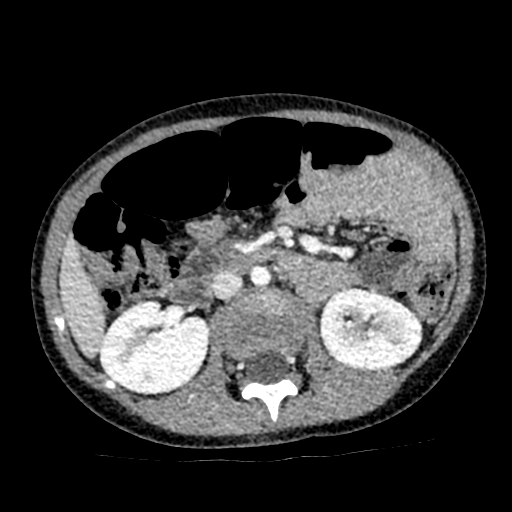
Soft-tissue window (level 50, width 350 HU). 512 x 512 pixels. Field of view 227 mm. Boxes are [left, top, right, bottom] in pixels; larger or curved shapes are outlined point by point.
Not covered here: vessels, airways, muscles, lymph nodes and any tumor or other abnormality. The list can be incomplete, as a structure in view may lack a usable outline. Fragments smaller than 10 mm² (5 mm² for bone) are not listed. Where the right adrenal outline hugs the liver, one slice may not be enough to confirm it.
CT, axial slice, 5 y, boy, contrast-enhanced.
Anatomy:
Spinal canal: outline 268,351 276,351 282,354 287,360 288,369 285,375 280,380 274,383 263,384 255,382 251,380 246,374 247,363 250,359 258,354
Liver: outline 70,238 104,321 101,341 93,358 85,355 77,345 68,325 60,296 61,261 66,241
Duodenum: outline 212,243 232,246 242,252 269,247 276,252 276,255 270,260 253,263 243,271 219,269 213,277 211,297 205,303 183,304 172,301 170,292 181,281 186,259 200,247
Small intestine: outline 212,215 218,215 223,218 229,226 228,231 222,238 216,241 204,242 198,246 194,238 188,233 185,223 187,221 206,218; outline 306,120 349,124 367,153 379,155 396,145 421,163 441,185 451,203 456,221 454,258 405,273 389,293 350,285 335,290 319,307 308,303 275,264 278,250 287,249 325,261 349,263 387,237 364,221 336,221 315,227 272,226 274,214 271,205 303,167
Large intestine: outline 257,115 290,117 301,122 301,167 295,177 275,199 259,207 231,210 221,205 182,220 163,219 173,236 189,236 193,241 193,248 181,265 179,281 165,297 139,299 116,314 106,315 83,267 73,235 74,215 85,197 92,190 101,188 100,180 113,164 152,142 180,132 218,128 232,120; outline 353,123 383,133 390,139 392,143 381,151 369,152 363,147 354,132; outline 450,263 456,265 455,284 447,307 439,321 424,321 395,296 395,287 408,274 428,266
Right kidney: outline 148,301 159,304 159,318 166,328 179,325 188,316 196,316 205,321 208,331 205,357 195,375 184,385 157,394 141,394 118,383 104,370 99,357 100,347 112,323 129,308
Left kidney: outline 347,288 377,292 407,307 423,327 415,352 405,360 380,370 357,369 334,360 322,342 320,320 330,297
Skeleton: [55, 318, 63, 329]; [106, 381, 114, 387]; outline 282,380 289,380 297,388 297,392 293,395 285,395 280,400 275,420 272,419 268,407 261,398 252,396 246,399 242,396 242,391 248,384 258,383 262,385 272,385
Outer skin contour: outline 271,93 317,96 373,110 415,126 449,152 471,186 483,223 486,275 479,314 465,343 436,384 403,411 370,427 342,435 242,449 183,449 148,441 116,427 84,405 59,377 44,351 36,326 31,291 32,255 41,222 68,177 97,150 136,124 195,102